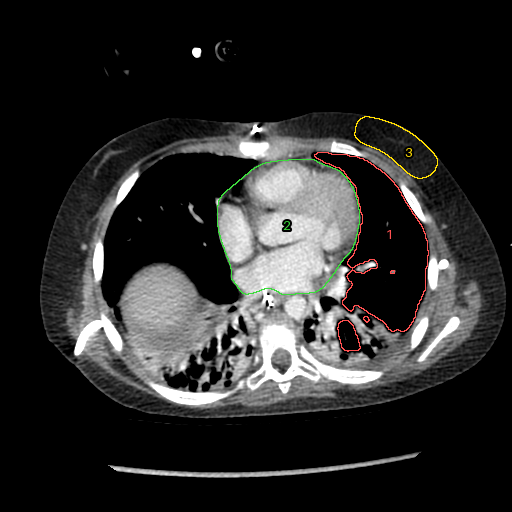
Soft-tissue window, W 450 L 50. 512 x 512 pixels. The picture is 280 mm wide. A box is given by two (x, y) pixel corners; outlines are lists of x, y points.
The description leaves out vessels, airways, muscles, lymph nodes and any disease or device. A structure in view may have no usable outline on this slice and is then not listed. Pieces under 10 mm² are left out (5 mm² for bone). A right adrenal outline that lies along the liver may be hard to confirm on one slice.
CT, axial slice, girl aged 8, with intravenous and oral contrast.
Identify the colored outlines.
1: left lung
2: heart
3: left breast
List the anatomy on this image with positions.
- Spinal canal: (271, 348)-(290, 366)
- Right lung: outline (177, 154) (230, 156) (253, 162) (220, 195) (213, 197) (217, 239) (229, 268) (227, 280) (235, 287) (237, 297) (229, 303) (213, 301) (182, 266) (166, 259) (153, 259) (129, 274) (121, 285) (117, 300) (110, 304) (102, 289) (104, 241) (110, 221) (138, 179) (161, 160) with a hole (188, 201) (196, 204) (194, 210) (204, 220) (203, 224) (196, 222) (188, 213); (170, 376)-(185, 386); (190, 367)-(200, 376)
- Left lung: outline (317, 152) (357, 156) (380, 169) (398, 187) (423, 228) (428, 250) (425, 290) (413, 321) (404, 331) (391, 331) (381, 320) (357, 305) (350, 311) (342, 304) (352, 284) (346, 276) (352, 269) (347, 261) (356, 248) (362, 215) (355, 186) (338, 167) (316, 158) (314, 154) with a hole (370, 259) (376, 262) (375, 268) (363, 273) (352, 269); (337, 320)-(360, 351); (363, 316)-(369, 322)
- Heart: outline (288, 159) (314, 159) (339, 170) (347, 178) (359, 209) (355, 242) (329, 280) (315, 292) (281, 294) (265, 288) (245, 294) (231, 279) (230, 265) (217, 226) (218, 200) (254, 167)
- Esophagus: (259, 291)-(281, 311)
- Right breast: outline (138, 128) (146, 128) (151, 131) (154, 135) (154, 147) (130, 164) (104, 194) (94, 197) (80, 193) (74, 186) (74, 180) (88, 161) (112, 140)
- Left breast: outline (364, 116) (394, 123) (415, 135) (436, 156) (437, 165) (435, 170) (426, 177) (414, 177) (383, 152) (360, 142) (355, 137) (354, 132) (357, 121)
- Liver: outline (158, 268) (175, 272) (182, 278) (188, 290) (188, 309) (184, 320) (178, 326) (164, 331) (149, 331) (141, 328) (131, 319) (126, 308) (125, 292) (136, 276)
- Bones: (93, 243)-(103, 280); outline (102, 315) (104, 315) (110, 321) (120, 337) (121, 345) (118, 350) (114, 348) (106, 335) (101, 321); (115, 173)-(137, 204); outline (154, 384) (174, 390) (194, 393) (201, 392) (226, 395) (209, 403) (182, 404) (164, 397) (153, 387); (239, 142)-(269, 157); outline (274, 324) (277, 326) (285, 325) (288, 330) (292, 331) (297, 356) (314, 369) (316, 366) (301, 354) (302, 346) (323, 366) (374, 371) (378, 372) (379, 375) (367, 382) (354, 384) (329, 379) (322, 374) (319, 375) (317, 381) (298, 374) (281, 382) (282, 384) (289, 382) (290, 384) (285, 393) (280, 389) (278, 385) (280, 383) (271, 378) (251, 389) (247, 385) (247, 380) (263, 364) (263, 349) (260, 343) (262, 330) (265, 326) with a hole (279, 347) (286, 349) (291, 354) (291, 365) (284, 374) (280, 374) (271, 366) (271, 355); (331, 142)-(361, 155); outline (402, 184) (413, 194) (420, 205) (421, 212) (429, 218) (428, 220) (422, 220) (412, 209) (402, 191); (412, 318)-(428, 347); outline (454, 316) (458, 318) (460, 321) (457, 327) (443, 337) (432, 348) (423, 360) (419, 361) (418, 360) (420, 356) (437, 337) (449, 320); (428, 258)-(438, 288)
- Skin surface: outline (314, 112) (357, 113) (398, 124) (421, 139) (453, 176) (485, 226) (505, 280) (507, 302) (499, 331) (488, 351) (465, 372) (430, 389) (387, 403) (337, 411) (192, 419) (143, 413) (105, 395) (54, 346) (44, 328) (40, 309) (40, 282) (50, 232) (62, 200) (81, 168) (110, 140) (157, 120) (191, 118) (267, 122)